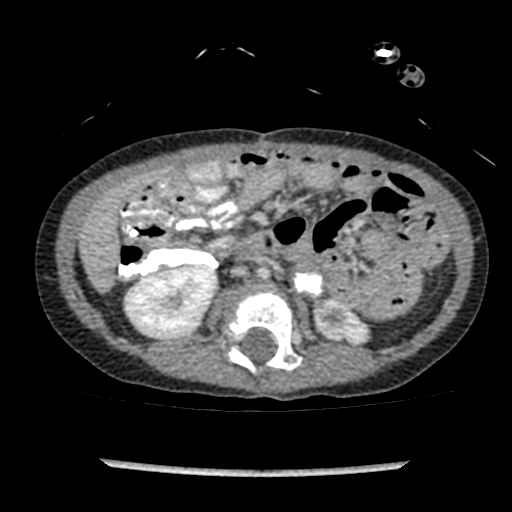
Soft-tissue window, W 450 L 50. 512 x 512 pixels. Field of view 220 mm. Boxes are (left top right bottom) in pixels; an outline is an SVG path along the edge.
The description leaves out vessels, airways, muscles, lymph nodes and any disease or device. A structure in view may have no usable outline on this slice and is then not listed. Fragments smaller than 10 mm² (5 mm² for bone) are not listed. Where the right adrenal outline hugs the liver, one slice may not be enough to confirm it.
Transverse CT slice, 2 y, boy, IV and oral contrast given.
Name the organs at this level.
Vertebral canal, liver, small bowel, large bowel, right kidney and left kidney.
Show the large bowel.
Outline M197 162L219 163L229 193L223 201L206 211L176 219L171 224L173 242L207 252L218 261V267L191 262L165 267L132 281H122L119 277L120 207L138 190Z; outline M299 266L316 267L322 271L324 276V285L323 291L320 295L316 297H311L296 293L292 290L290 286V274L294 269Z.
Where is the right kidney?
Outline M192 265L208 266L216 277L215 289L193 330L174 338H158L141 331L126 309L129 291L150 276Z.
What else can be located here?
- Vertebral canal: outline M255 327H262L267 329L275 336L277 341V349L275 353L264 362H258L250 359L244 354L242 350V341L245 335L251 328Z
- Liver: outline M163 169L168 170L136 188L118 206L115 215L117 273L110 287L105 290L99 289L90 277L80 246L81 231L92 206L97 198L110 188L137 176Z
- Small bowel: outline M252 150H286L357 160L391 168L417 181L432 196L445 217L450 249L436 265L419 268L421 285L413 306L393 317L376 319L333 294L319 265L274 255L210 251L178 241L174 226L179 220L208 212L230 199L226 161L232 154Z
- Left kidney: outline M322 300L339 302L351 310L365 324L367 328V338L360 343H349L334 339L323 333L318 328L315 319L316 305Z
- Bone: (228 347 255 371); outline M268 292L282 299L291 313L289 344L292 352L300 357L301 361L290 370L275 368L267 364L278 349L277 340L269 329L262 326H252L242 333L239 338H236L229 326L237 319L236 311L241 302L249 296Z
- Body surface (skin): outline M292 127L346 130L393 142L443 168L473 198L487 239V280L471 325L444 356L404 385L377 395L297 401L241 400L165 392L120 381L87 361L58 334L38 294L35 249L46 211L67 182L106 154L154 136L214 128L265 131Z